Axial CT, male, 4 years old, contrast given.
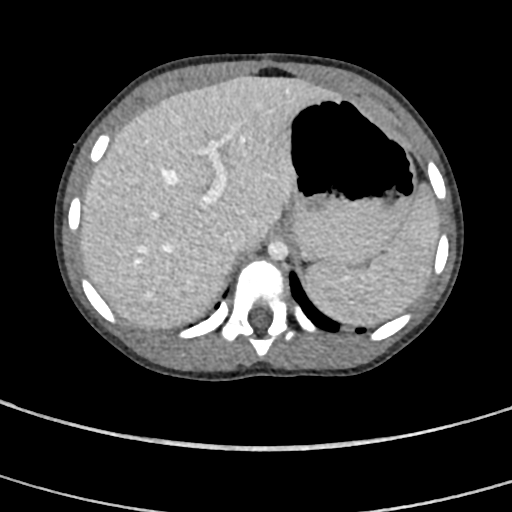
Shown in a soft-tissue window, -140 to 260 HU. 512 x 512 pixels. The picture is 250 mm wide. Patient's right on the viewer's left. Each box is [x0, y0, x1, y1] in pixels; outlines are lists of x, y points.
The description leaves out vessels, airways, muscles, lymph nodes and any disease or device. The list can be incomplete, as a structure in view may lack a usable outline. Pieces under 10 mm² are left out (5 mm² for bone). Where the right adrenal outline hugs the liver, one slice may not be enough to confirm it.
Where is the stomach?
Outline 326,97 353,101 394,136 407,150 417,180 413,199 395,234 375,258 363,265 347,265 326,259 309,261 300,253 294,236 294,189 286,151 286,125 295,109.
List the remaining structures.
- Spinal canal: [248, 304, 272, 330]
- Left lung: outline 293,275 297,279 301,287 301,291 305,295 307,301 324,318 336,324 336,326 333,329 328,329 317,325 306,314 306,312 296,300 292,292 292,286 290,282 291,277
- Liver: outline 244,76 294,78 338,94 313,97 287,114 283,125 284,155 291,186 287,201 268,233 232,264 207,311 189,323 172,328 153,329 136,325 110,307 84,269 80,222 88,184 113,138 130,120 175,94
- Spleen: outline 424,182 430,187 435,202 438,240 429,277 420,294 396,315 374,324 351,325 328,315 310,296 306,279 308,267 321,261 347,267 365,266 374,261 399,232
- Bones: [68, 198, 80, 229]; outline 84,280 92,286 109,308 113,316 113,321 106,319 91,304 83,288; [91, 135, 109, 161]; outline 222,302 225,302 227,307 227,313 223,320 215,328 198,336 182,337 180,335 184,330 191,328 209,318 220,307; outline 255,261 270,263 279,271 282,279 282,290 278,298 285,304 286,328 274,337 263,355 258,354 250,341 250,339 267,340 272,337 268,329 273,321 274,312 268,300 262,296 252,303 247,313 247,322 252,329 250,334 239,333 232,340 228,340 222,334 223,328 229,321 234,309 240,274 244,268; [296, 307, 314, 331]; outline 404,315 408,315 409,318 406,323 397,331 379,340 372,339 372,334 380,327; [428, 162, 445, 198]; [435, 235, 448, 273]
- Skin surface: outline 219,53 304,54 341,60 364,68 393,86 413,106 447,158 463,218 463,249 455,282 429,325 401,350 368,371 344,377 251,377 228,382 193,381 162,375 136,363 103,338 83,317 66,289 55,251 54,208 64,167 78,138 96,115 143,73 173,60